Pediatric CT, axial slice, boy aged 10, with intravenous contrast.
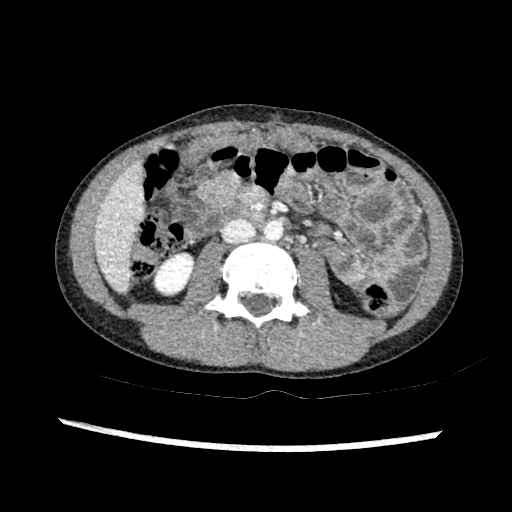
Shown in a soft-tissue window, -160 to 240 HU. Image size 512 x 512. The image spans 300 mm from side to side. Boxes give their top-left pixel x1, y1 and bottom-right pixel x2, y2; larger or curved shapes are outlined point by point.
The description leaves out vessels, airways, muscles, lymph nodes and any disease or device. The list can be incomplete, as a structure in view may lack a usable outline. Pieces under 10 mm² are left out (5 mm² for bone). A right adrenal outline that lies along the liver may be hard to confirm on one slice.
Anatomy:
| Organ or tissue | Where |
|---|---|
| Liver | outline [140, 159, 142, 161, 140, 175, 142, 209, 130, 243, 127, 289, 124, 293, 120, 293, 111, 286, 100, 268, 95, 249, 96, 221, 100, 206, 112, 185, 124, 171] |
| Duodenum | outline [235, 203, 245, 204, 249, 208, 252, 216, 248, 219, 235, 217, 212, 231, 209, 231, 203, 227, 202, 219, 204, 214, 208, 210, 225, 207] |
| Small bowel | outline [263, 145, 287, 153, 327, 145, 345, 146, 361, 150, 395, 171, 411, 192, 426, 245, 421, 261, 422, 278, 410, 301, 399, 303, 377, 281, 360, 290, 348, 286, 318, 246, 321, 238, 350, 246, 342, 230, 317, 211, 302, 213, 278, 197, 250, 204, 235, 201, 209, 208, 200, 220, 204, 234, 188, 237, 185, 224, 173, 217, 168, 207, 171, 200, 184, 198, 196, 189, 196, 169, 214, 150, 223, 146, 233, 146, 248, 153] |
| Large bowel | outline [279, 127, 297, 131, 315, 142, 316, 146, 290, 151, 272, 143, 262, 143, 243, 150, 227, 143, 210, 150, 191, 168, 184, 167, 176, 174, 175, 184, 181, 194, 177, 197, 156, 197, 153, 201, 184, 226, 185, 246, 163, 257, 149, 277, 133, 281, 130, 278, 132, 242, 136, 228, 149, 207, 142, 197, 146, 156, 157, 148, 181, 148, 203, 136, 267, 132]; x1=362 y1=283 x2=404 y2=316 |
| Right kidney | x1=154 y1=253 x2=193 y2=295 |
| Bone | outline [257, 242, 274, 245, 290, 257, 298, 275, 291, 294, 295, 303, 308, 310, 305, 314, 293, 313, 289, 321, 276, 317, 257, 326, 246, 317, 227, 317, 222, 311, 206, 308, 217, 296, 223, 300, 227, 295, 229, 284, 224, 279, 221, 269, 230, 254, 242, 245] with a hole [242, 291, 265, 292, 270, 295, 273, 293, 279, 295, 282, 302, 268, 314, 255, 318, 237, 300, 237, 294] |
| Body surface (skin) | outline [227, 104, 309, 110, 343, 118, 403, 152, 434, 181, 455, 217, 461, 238, 463, 266, 455, 302, 445, 320, 428, 338, 385, 363, 355, 373, 323, 379, 284, 379, 260, 373, 206, 373, 162, 365, 114, 345, 79, 318, 60, 288, 55, 246, 62, 215, 80, 182, 104, 157, 129, 140, 188, 114] |